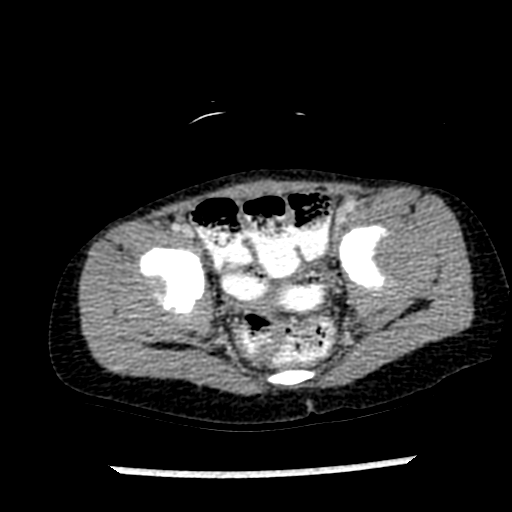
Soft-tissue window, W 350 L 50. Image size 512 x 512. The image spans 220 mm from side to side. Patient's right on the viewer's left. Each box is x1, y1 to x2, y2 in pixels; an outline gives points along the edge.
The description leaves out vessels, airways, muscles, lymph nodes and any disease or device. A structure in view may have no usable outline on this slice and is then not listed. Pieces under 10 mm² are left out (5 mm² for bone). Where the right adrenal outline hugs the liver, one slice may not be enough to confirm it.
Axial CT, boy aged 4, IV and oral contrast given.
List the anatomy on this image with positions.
[{"structure": "large bowel", "location": ["outline [300, 189, 328, 191, 338, 197, 331, 223, 331, 245, 325, 255, 329, 299, 322, 309, 297, 314, 284, 326, 269, 364, 262, 368, 244, 356, 231, 335, 218, 277, 192, 225, 189, 207, 208, 195, 245, 197]"]},
{"structure": "rectum", "location": ["x1=272 y1=314 x2=334 y2=369"]},
{"structure": "bone", "location": ["outline [156, 247, 182, 249, 191, 252, 199, 259, 203, 272, 203, 292, 194, 301, 191, 310, 187, 313, 177, 313, 174, 307, 165, 309, 161, 302, 166, 294, 166, 281, 160, 275, 145, 275, 141, 271, 140, 261, 142, 256]", "x1=268 y1=370 x2=313 y2=384", "x1=340 y1=226 x2=385 y2=288"]},
{"structure": "body surface (skin)", "location": ["outline [256, 169, 311, 169, 402, 180, 438, 188, 462, 200, 482, 223, 510, 278, 510, 302, 488, 355, 479, 363, 424, 391, 390, 403, 264, 425, 224, 425, 163, 415, 85, 395, 64, 383, 50, 357, 49, 319, 60, 277, 76, 252, 107, 224, 151, 201, 222, 176]"]}]